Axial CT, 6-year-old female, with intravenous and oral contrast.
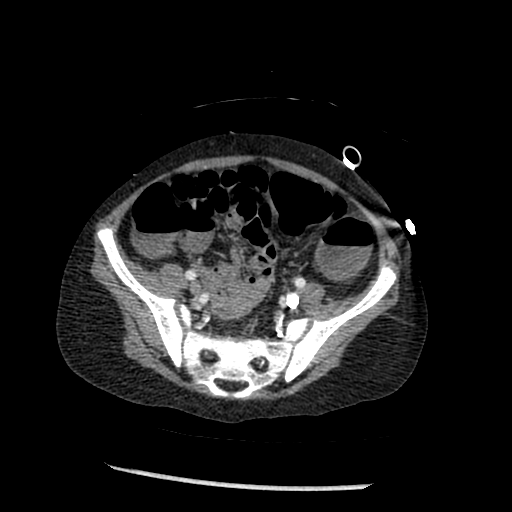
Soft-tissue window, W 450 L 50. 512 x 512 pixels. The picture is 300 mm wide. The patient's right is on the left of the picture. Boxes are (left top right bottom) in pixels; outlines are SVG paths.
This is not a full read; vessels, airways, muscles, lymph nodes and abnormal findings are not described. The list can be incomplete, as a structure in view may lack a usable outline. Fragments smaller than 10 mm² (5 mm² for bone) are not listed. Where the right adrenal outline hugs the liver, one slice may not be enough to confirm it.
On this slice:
The large bowel is at outline M156 180L164 181L179 203L188 202L199 214L215 223V234L204 252L193 254L177 250L169 257L151 260L133 249L129 239L132 228L130 208L135 198Z; outline M194 263L201 264L204 266H217L223 263L230 264L231 272L226 284L217 291L208 290L202 284L193 266Z; outline M272 167L301 176L328 190L333 200V209L323 224L310 227L295 238L288 237L274 228L275 218L268 194V174Z; outline M352 214H363L373 224V246L367 261L356 276L348 281H332L324 277L316 267L313 250L326 228Z; area 41.2 cm². Small bowel at outline M244 164H254L266 170L270 232L277 253L273 263V282L260 301L245 315L228 320L215 312L210 305V296L225 290L232 281L235 264L231 258V247L239 254L243 278L250 272L249 260L254 250L236 229L228 225L224 215H207L198 211L190 199L179 200L170 180L177 175L203 170L221 172Z; outline M335 193H340L346 198L348 207L344 214L332 219L335 211V201L333 197Z; area 28.3 cm². Bone: outline M106 228L111 230L118 253L133 277L152 294L175 301L173 309L182 330V354L188 332L236 343L249 340L284 342L288 324L306 318L301 335L289 341L293 347L311 329L314 320H328L360 302L377 281L383 267H388L395 279L372 306L330 334L310 362L289 381L285 379V373L293 347L287 362L272 382L249 395L236 397L234 394L247 388L249 383L244 379L218 377L213 383L227 394L216 395L194 378L183 355L178 366L174 363L151 310L114 270L98 236V232Z with a hole M203 347L216 351L220 361L214 365L199 361L197 353Z with a hole M259 355H264L270 366L255 371L247 363Z; (180 305 190 326). Body surface (skin) at outline M228 132L283 136L340 157L351 172L362 175L379 193L405 229L427 306V331L413 370L391 393L317 415L294 414L225 423L177 409L128 401L89 383L64 359L56 334L62 276L70 253L90 217L111 194L161 156L196 140Z.